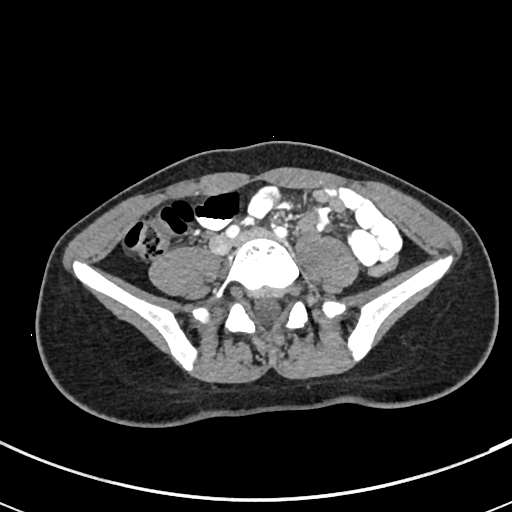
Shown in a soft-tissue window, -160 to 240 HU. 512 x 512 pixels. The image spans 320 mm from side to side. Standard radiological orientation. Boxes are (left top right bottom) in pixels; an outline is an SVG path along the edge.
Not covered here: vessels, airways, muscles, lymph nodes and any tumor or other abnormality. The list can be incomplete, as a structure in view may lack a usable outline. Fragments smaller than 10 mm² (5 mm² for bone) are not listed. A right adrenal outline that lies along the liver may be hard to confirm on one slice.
Pediatric CT, axial slice, 16 y, female, with contrast.
Outlined structures:
Small intestine: outline M253 181L271 182L280 185L293 199V207L291 209L272 208L261 220L244 213L218 231L209 230L196 221L193 207L197 202L208 196L227 192Z; outline M334 186H343L362 195L394 223L402 242L397 253L382 262L369 266L362 264L347 240L352 230L361 228L354 212L349 208L340 213L329 211L326 214L333 224L331 233L305 235L301 232L298 221L313 206L326 207L329 204L327 201L323 203L316 201L312 192Z. Large intestine at outline M171 200H184L191 205L194 219L189 230L182 236L174 237L167 250L151 262L143 263L130 259L121 247L122 239L128 229L149 210Z; outline M396 255L398 257V264L392 272L382 277H371L368 274V269L371 266L375 264H382L391 257Z. The bones are at outline M76 261L85 264L138 299L171 312L179 328L196 352L192 368L188 370L182 365L172 354L165 338L148 320L125 304L83 282L74 271L73 264Z; (193 308 207 321); outline M258 238L269 239L282 246L296 265L299 272L297 276L283 288L263 285L254 290L248 289L237 280H230L218 296L217 293L228 276L237 251L246 242Z; (226 303 254 332); (287 302 307 328); (323 302 345 317); outline M449 256L451 257V262L442 275L394 308L379 325L367 352L356 360L348 346V339L358 323L361 309L372 300L398 286L424 268Z. Skin surface at outline M276 140L322 146L371 164L438 198L472 226L489 256L499 303L497 332L483 364L455 390L431 401L399 408L337 404L217 417L171 427H134L97 417L70 401L47 374L35 333L36 307L44 270L60 237L113 196L174 162L208 150Z.